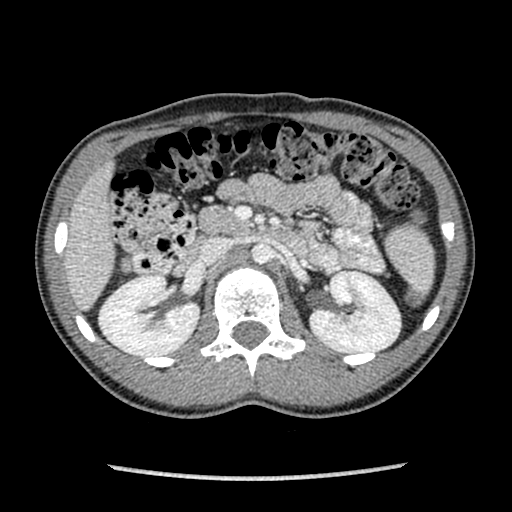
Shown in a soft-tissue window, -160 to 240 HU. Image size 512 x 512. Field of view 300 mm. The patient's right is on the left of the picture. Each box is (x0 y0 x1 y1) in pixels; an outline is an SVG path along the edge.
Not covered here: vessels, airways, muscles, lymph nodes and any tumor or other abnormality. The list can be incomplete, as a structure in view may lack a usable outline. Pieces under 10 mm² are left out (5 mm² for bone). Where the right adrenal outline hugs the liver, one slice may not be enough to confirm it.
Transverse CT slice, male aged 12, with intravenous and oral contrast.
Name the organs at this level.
Vertebral canal, liver, spleen, pancreas, duodenum, small bowel, large bowel, right kidney and left kidney.
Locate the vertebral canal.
At (230 320 269 349).
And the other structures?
Liver: outline M112 159L116 162V170L109 183L107 199L115 266L111 278L93 306L83 312L72 299L66 276L64 251L68 239L69 214L83 186Z; area 18.7 cm²
Spleen: outline M403 222L416 224L427 235L434 247L436 271L433 287L429 295H425L411 286L391 264L384 252L383 244L386 232Z; area 9.3 cm²
Pancreas: (198 205 249 235); area 4.2 cm²
Duodenum: outline M201 235L205 238V241L199 246L195 259L186 268L181 276H173V269L184 258L194 240Z; area 1.6 cm²
Small bowel: outline M326 171L370 207L374 226L371 235L386 266L382 275L357 268H343L326 275L308 260L296 257L288 246L268 233V228L284 220L277 210L248 201L228 204L216 194L218 186L229 178L246 181L254 173H266L285 183L301 184L314 181Z; area 33.1 cm²
Large bowel: outline M134 168L151 173L156 190L172 193L184 210L194 212L196 216L195 236L182 259L167 275H124L118 267V259L127 253L113 239L109 190L116 173Z; outline M197 125L210 126L224 133L247 128L252 133L251 148L241 157L233 151L222 155L220 159L225 168V177L219 181L209 178L199 189H185L175 183L169 172L155 171L146 166L143 156L153 148L157 138Z; outline M285 120H297L314 132L362 133L392 149L407 163L410 177L421 190L419 207L427 213V221L417 224L410 219L408 211L390 209L376 198L371 185L358 186L342 179L339 169L344 154L341 151L328 169L320 168L310 181H285L278 177L260 151V128L269 122Z; (404 287 425 308); area 68.1 cm²
Right kidney: outline M147 275H162L166 280L163 290L149 302L148 311L157 313L154 318L157 322L167 311L191 301L197 303L200 309L191 335L180 347L164 355L139 356L128 353L111 343L98 325V312L110 294L122 284Z; area 18.8 cm²
Left kidney: outline M345 270L362 272L377 281L400 313L399 333L384 349L341 353L320 341L310 329L309 317L317 309L340 315L354 312L356 305L353 302L339 305L330 293V280Z; area 18.2 cm²
Bone: (54 222 67 252); (76 316 95 341); (145 357 173 367); outline M240 268L256 270L271 280L277 292L279 322L283 332L305 343L302 350L287 359L270 353L260 354L253 374L240 353L217 361L214 355L205 356L201 352L219 333V323L214 313L218 284L228 274Z with a hole M248 319L260 321L270 331L252 350L242 347L230 336L234 325Z; (344 353 374 365); (422 306 439 329); (442 222 453 240)
Body surface (skin): outline M221 92H289L340 98L375 108L420 131L437 148L453 172L473 228L475 261L469 293L453 329L433 357L403 388L378 405L351 415L317 419L295 417L257 405L199 419L163 417L128 405L108 392L82 367L53 328L38 289L34 248L42 204L62 161L84 137L105 124L185 98Z